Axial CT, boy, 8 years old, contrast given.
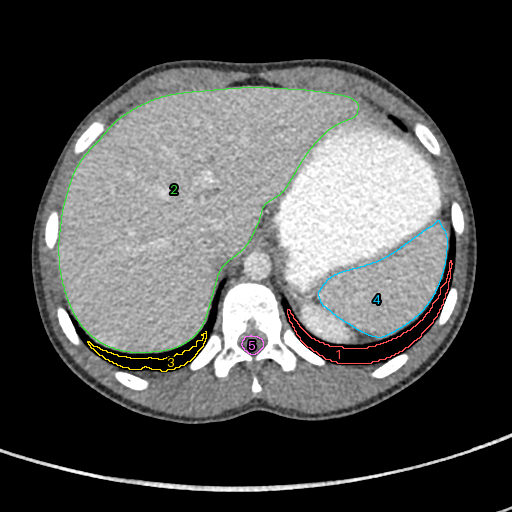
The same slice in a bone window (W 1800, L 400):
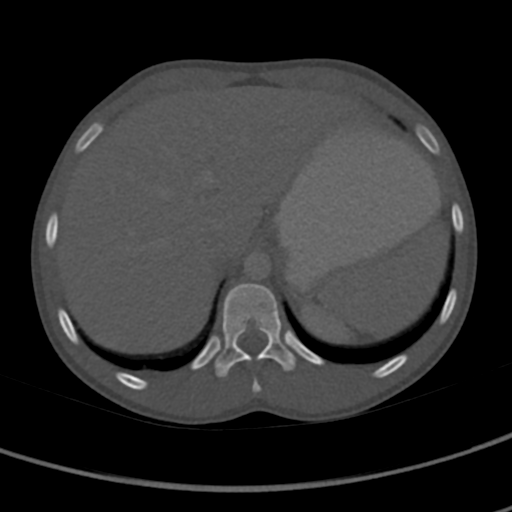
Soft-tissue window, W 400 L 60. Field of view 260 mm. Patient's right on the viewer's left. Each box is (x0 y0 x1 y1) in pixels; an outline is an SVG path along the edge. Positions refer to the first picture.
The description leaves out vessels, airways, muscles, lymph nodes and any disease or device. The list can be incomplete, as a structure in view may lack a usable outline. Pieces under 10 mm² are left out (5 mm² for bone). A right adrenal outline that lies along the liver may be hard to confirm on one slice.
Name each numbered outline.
1: left lung
2: liver
3: right lung
4: spleen
5: spinal canal
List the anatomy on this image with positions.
| Structure | Location |
|---|---|
| Liver | outline M240 87L305 89L340 94L357 102V114L329 129L308 151L285 189L264 205L248 243L221 268L205 320L192 338L177 347L151 352L123 351L99 342L74 315L59 269L62 209L77 165L117 119L141 104L170 94Z; about 123.5 cm² on this slice |
| Right lung | outline M205 331V341L203 346L195 356L184 365H181L174 369H168L166 371L151 369L145 366L141 369H129L127 367H122L99 355L90 347L87 342L89 341L94 346H97L103 350L117 354L119 356H126L131 358L151 357L162 359L168 356H173L176 353L181 354L184 350H188L192 346H195L196 341L202 339L203 336L201 334L205 333Z; about 3.5 cm² on this slice |
| Spinal canal | (241 335 263 354) |
| Stomach | outline M360 118L387 128L425 156L440 183L441 207L428 225L390 252L331 273L305 295L290 287L282 276L272 238V213L320 140L337 126Z; about 50.3 cm² on this slice |
| Left lung | outline M450 260L452 264L448 289L437 316L419 338L402 351L385 359L371 363H337L325 359L300 340L289 321L287 309L290 310L299 325L312 338L330 346L366 348L385 342L409 330L429 311L432 303L440 293V287L446 281Z; about 7.0 cm² on this slice |
| Left kidney | outline M304 303L316 304L341 321L358 335L357 342H333L315 335L304 325L299 318L300 308Z; about 3.6 cm² on this slice |
| Spleen | outline M437 220L447 237L443 272L428 304L408 323L385 336H371L322 305L318 291L328 278L387 256Z; about 21.5 cm² on this slice |
| Skeleton | (45 212 58 247); (58 308 78 344); outline M95 122L101 124L103 129L84 150L76 152L75 145L77 141L83 133Z; (115 372 147 390); outline M214 335L217 336L220 340V349L203 366L195 370L192 369L191 364L206 346L211 337Z; outline M242 283L262 285L273 294L281 322L279 338L295 357L293 369L284 370L270 357L256 359L268 339L265 333L254 327L247 328L241 333L236 342L251 359L237 361L223 377L216 374L215 361L225 345L222 330L224 300L232 288Z; (252 378 261 392); outline M287 330H290L294 336L307 349L318 356L323 361V363L321 365H318L309 362L286 344L284 342V334Z; outline M403 354L407 356V359L395 371L383 377H376L372 375L378 368L397 356Z; outline M418 124L426 127L435 138L439 146L438 153L436 154L431 152L421 142L416 134V126Z; (439 289 456 324); (451 203 464 233) |
| Outer skin contour | outline M302 59L341 60L376 72L414 100L447 141L467 188L475 225L473 288L455 337L441 357L407 387L365 411L340 419L303 421L253 412L216 422L178 423L148 417L119 405L85 383L62 360L46 333L36 302L32 278L34 221L60 153L76 127L95 106L128 79L152 66L178 60L273 62Z |